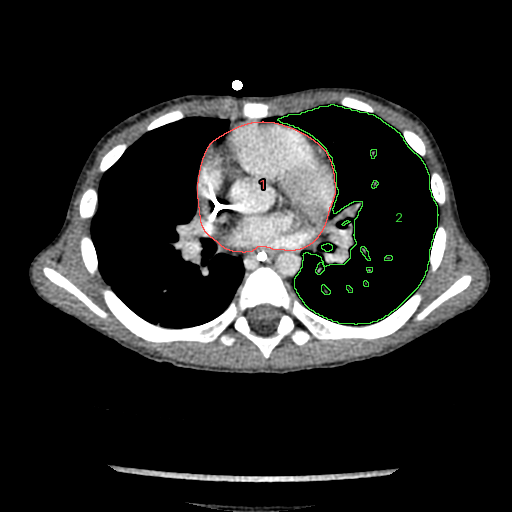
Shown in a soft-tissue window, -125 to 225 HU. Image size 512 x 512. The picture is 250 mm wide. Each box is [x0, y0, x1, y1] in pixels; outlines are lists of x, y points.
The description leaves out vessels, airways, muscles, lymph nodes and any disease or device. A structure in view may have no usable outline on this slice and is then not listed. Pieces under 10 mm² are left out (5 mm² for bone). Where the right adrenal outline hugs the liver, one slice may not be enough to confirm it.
Axial CT image, 6-year-old male, IV and oral contrast given.
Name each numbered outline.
1: heart
2: left lung
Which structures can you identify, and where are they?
| Label | Position |
|---|---|
| Right lung | outline 185,118 216,118 226,120 228,124 205,146 195,176 195,212 186,223 175,225 177,238 167,244 185,262 194,264 205,277 210,269 202,261 202,242 209,239 215,245 215,256 225,254 241,261 243,275 233,296 218,315 197,325 169,327 140,316 106,282 92,239 92,220 100,208 99,191 104,174 146,133 |
| Heart | outline 262,121 282,124 307,135 326,151 331,161 335,194 325,225 312,243 300,249 258,246 252,251 232,251 210,237 200,222 197,182 207,147 238,126 |
| Vertebral canal | outline 259,305 270,305 274,307 280,314 280,318 275,331 269,337 257,336 250,328 248,315 255,307 |
| Esophagus | [256, 248, 270, 263] |
| Left lung | outline 330,104 373,114 399,132 425,164 431,195 437,205 437,227 423,279 396,309 370,323 338,323 327,319 309,309 294,288 303,253 320,256 325,266 343,264 356,243 354,219 362,202 354,201 333,213 338,190 332,158 311,135 277,120 288,114 299,114; [321, 243, 332, 251] |
| Bone | outline 44,268 49,268 64,277 93,304 103,311 105,315 103,317 98,315 73,293 54,283 45,274; [79, 190, 96, 217]; [81, 238, 97, 271]; [100, 145, 124, 170]; outline 107,292 111,292 115,295 138,317 162,330 177,331 200,326 220,316 232,304 236,308 236,313 227,325 210,341 172,340 154,342 135,334 114,315 105,299; [148, 111, 182, 129]; [222, 335, 232, 345]; outline 284,316 287,316 291,319 293,326 289,331 282,336 272,348 267,357 263,354 255,343 244,333 238,330 235,326 237,319 239,317 242,317 245,319 247,323 249,328 249,334 257,338 271,339 280,334 278,331 278,326 281,319; outline 262,267 271,269 280,278 289,298 288,306 286,308 282,305 274,305 268,302 263,302 242,309 240,304 241,292 246,281 253,272; [244, 104, 267, 117]; outline 413,296 417,296 419,301 412,314 395,331 372,339 359,337 326,339 317,337 293,312 294,302 297,302 313,314 335,324 351,328 364,328 384,320; [293, 332, 309, 344]; [342, 98, 372, 111]; [404, 132, 425, 154]; outline 465,275 468,275 470,277 470,281 464,289 444,300 423,318 418,318 419,314 455,282; outline 440,228 443,229 446,235 445,247 439,265 434,269 432,266 430,255 436,233; [431, 174, 445, 202] |
| Body surface (skin) | outline 316,88 347,88 373,94 408,110 427,127 447,169 463,228 487,266 487,288 472,307 406,345 370,359 289,373 220,373 179,367 135,353 52,306 37,293 30,277 34,259 62,225 80,173 94,147 117,124 147,108 184,96 271,97 |